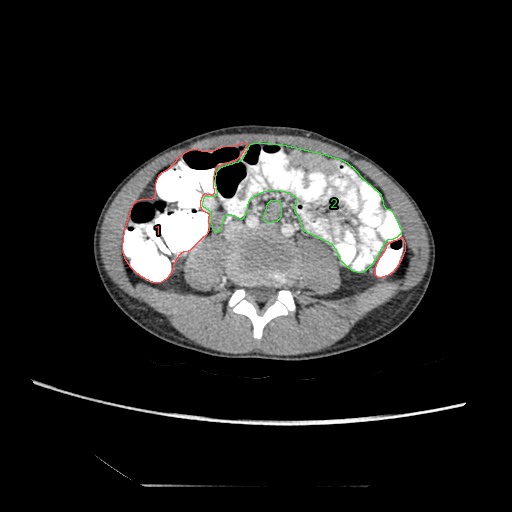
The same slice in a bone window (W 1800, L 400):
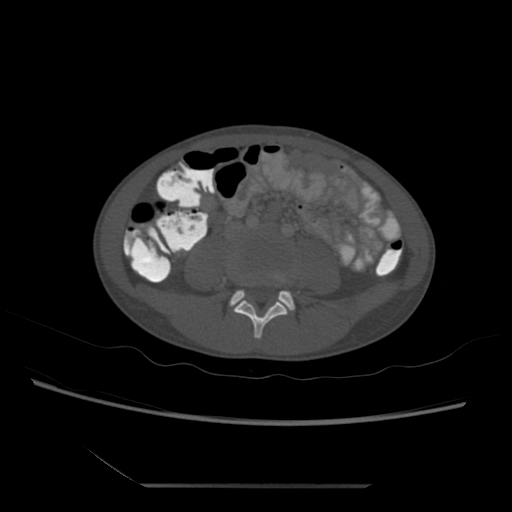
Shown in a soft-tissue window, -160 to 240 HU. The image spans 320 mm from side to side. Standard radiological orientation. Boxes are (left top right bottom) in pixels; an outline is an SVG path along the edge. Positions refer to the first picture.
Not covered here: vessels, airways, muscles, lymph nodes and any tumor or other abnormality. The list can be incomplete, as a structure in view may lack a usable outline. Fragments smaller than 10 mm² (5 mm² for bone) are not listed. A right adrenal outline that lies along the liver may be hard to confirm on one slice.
Pediatric CT, axial slice, 10-year-old boy.
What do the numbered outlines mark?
1: large bowel
2: small bowel
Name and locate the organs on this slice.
Large bowel at outline M239 143L247 144L241 155L215 169L214 193H205L201 198L200 206L209 214L207 234L178 256L170 275L163 281L152 282L136 273L122 252L124 229L132 204L136 200L153 198L158 175L184 152L191 149L210 151Z; outline M400 237H402L405 242V251L399 264L390 274L382 277H377L374 271L379 257L389 242L396 240Z. The small bowel is at outline M252 143L281 144L347 162L381 194L384 206L393 212L401 233L384 243L366 270L353 271L340 260L330 243L302 229L293 208L296 198L279 190L255 195L249 200L242 219L227 214L220 230L215 232L211 213L202 206L203 198L217 193L216 171L240 160Z; (263 200 281 222). The bone is at outline M237 290H243L245 295L242 298L254 307L256 313L259 316H262L267 309L277 301L278 294L282 290H286L291 294L294 308L292 310H289L285 315H279L272 318L263 327L261 336L259 338H256L253 335L254 327L251 320L246 315L236 313L233 310L235 307L229 304L231 297Z; (272 272 285 284). The body surface (skin) is at outline M241 125L301 128L335 140L380 166L416 203L431 231L434 264L420 301L394 330L361 347L314 359L284 361L220 357L161 339L132 320L112 299L101 280L94 256L96 224L110 195L131 172L163 150L205 132Z.